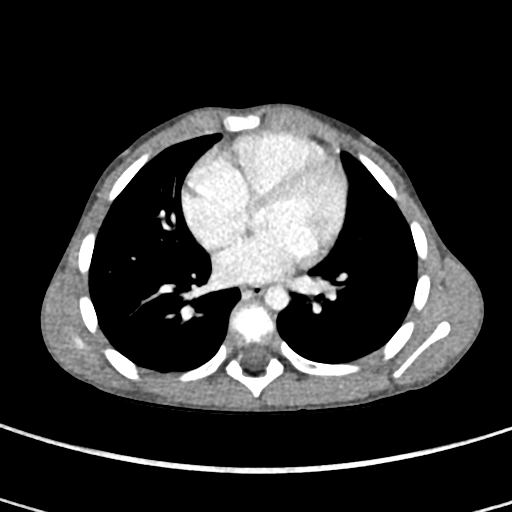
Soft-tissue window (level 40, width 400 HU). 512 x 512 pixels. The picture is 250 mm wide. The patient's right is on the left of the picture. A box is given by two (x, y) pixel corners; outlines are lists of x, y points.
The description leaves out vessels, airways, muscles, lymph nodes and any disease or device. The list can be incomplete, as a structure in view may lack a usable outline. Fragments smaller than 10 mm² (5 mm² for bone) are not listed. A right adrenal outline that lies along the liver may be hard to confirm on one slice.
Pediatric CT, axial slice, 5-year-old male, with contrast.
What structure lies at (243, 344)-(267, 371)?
Spinal canal.
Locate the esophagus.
At (249, 286)-(265, 297).
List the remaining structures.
Right lung: outline (213, 134) (218, 139) (191, 164) (179, 190) (183, 221) (209, 258) (209, 274) (204, 283) (191, 283) (188, 289) (178, 291) (180, 307) (176, 312) (167, 313) (163, 319) (171, 320) (178, 316) (182, 326) (193, 318) (201, 318) (205, 314) (192, 303) (213, 292) (235, 288) (239, 297) (229, 310) (222, 341) (206, 361) (189, 369) (164, 371) (139, 365) (112, 344) (98, 321) (90, 294) (90, 265) (96, 239) (114, 201) (151, 160) (171, 146) with a hole (162, 207) (167, 218) (172, 210) (176, 213) (174, 232) (163, 230) (154, 217) with a hole (169, 281) (178, 287) (175, 293) (158, 296) (134, 311) (141, 299)
Heart: outline (265, 127) (301, 132) (339, 160) (346, 180) (343, 216) (330, 247) (313, 265) (286, 279) (258, 286) (247, 282) (234, 285) (215, 274) (210, 254) (188, 226) (182, 207) (182, 189) (189, 172) (214, 146) (237, 134)
Left lung: outline (345, 153) (373, 177) (405, 220) (415, 248) (415, 288) (399, 326) (382, 345) (346, 361) (316, 361) (301, 355) (288, 344) (278, 330) (277, 320) (295, 295) (304, 297) (311, 313) (317, 315) (322, 311) (324, 301) (334, 302) (345, 287) (343, 282) (349, 277) (346, 271) (340, 271) (333, 279) (310, 273) (329, 256) (340, 235) (351, 226) (352, 185) (342, 161)
Bones: (77, 340)-(81, 346); (78, 234)-(93, 272); (80, 297)-(96, 332); outline (108, 349) (116, 351) (129, 360) (135, 368) (137, 377) (134, 379) (129, 378) (118, 371) (106, 356) (105, 351); outline (144, 155) (147, 155) (147, 158) (143, 164) (123, 188) (112, 199) (110, 199) (110, 192) (118, 178) (134, 162); outline (222, 346) (225, 347) (225, 356) (215, 370) (207, 375) (196, 379) (181, 379) (183, 375) (203, 366) (210, 361) (218, 353); (225, 116)-(258, 130); outline (272, 359) (275, 359) (279, 362) (282, 366) (282, 371) (279, 375) (270, 381) (259, 392) (257, 396) (255, 396) (247, 386) (231, 376) (226, 369) (230, 362) (234, 360) (237, 362) (241, 369) (241, 373) (244, 376) (251, 378) (259, 378) (263, 377) (267, 373) (266, 369); (232, 305)-(273, 341); outline (282, 342) (284, 342) (298, 356) (311, 362) (330, 365) (349, 365) (355, 366) (357, 369) (355, 371) (341, 375) (319, 375) (302, 371) (298, 369) (282, 352); outline (360, 155) (365, 156) (373, 162) (387, 176) (394, 187) (396, 193) (395, 197) (388, 193) (380, 184) (363, 163) (360, 158); outline (409, 322) (413, 324) (410, 336) (397, 352) (391, 357) (386, 358) (384, 352) (386, 345) (396, 332) (403, 325); outline (443, 321) (446, 321) (449, 324) (450, 330) (448, 333) (426, 347) (401, 374) (396, 377) (394, 373); (411, 222)-(427, 258); (414, 276)-(429, 309)
Skin surface: outline (260, 104) (293, 104) (326, 114) (364, 134) (399, 163) (440, 238) (469, 271) (481, 294) (483, 317) (470, 347) (444, 375) (424, 387) (364, 403) (321, 408) (257, 411) (170, 405) (109, 393) (70, 374) (46, 345) (40, 320) (42, 305) (56, 267) (104, 171) (133, 142) (175, 116) (210, 106) (236, 109)